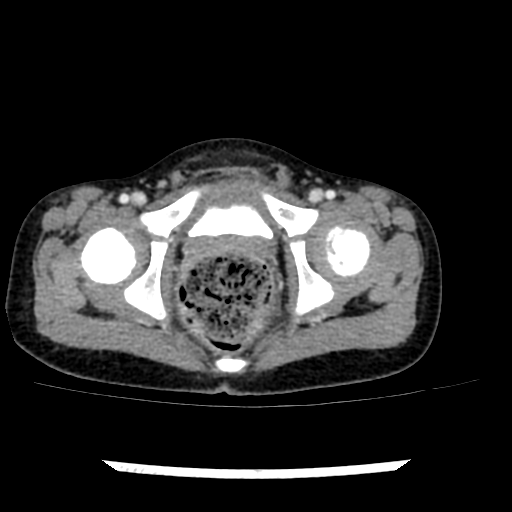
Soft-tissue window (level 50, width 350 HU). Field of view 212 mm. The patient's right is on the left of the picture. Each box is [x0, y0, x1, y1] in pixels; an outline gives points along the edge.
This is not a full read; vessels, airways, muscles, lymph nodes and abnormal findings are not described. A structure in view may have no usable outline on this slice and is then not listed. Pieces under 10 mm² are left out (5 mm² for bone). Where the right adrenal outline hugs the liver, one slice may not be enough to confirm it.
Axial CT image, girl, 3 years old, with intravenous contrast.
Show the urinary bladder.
Outline 225,180 242,180 254,187 274,227 272,244 243,240 190,242 182,238 180,234 182,224 204,196 215,185; 7.5 cm².
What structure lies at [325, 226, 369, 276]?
Left femoral head.
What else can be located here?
- Right femoral head: [81, 228, 135, 283]; 4.0 cm²
- Rectum: outline 222,248 257,256 268,264 275,279 273,304 265,323 249,347 234,355 214,352 190,336 180,325 174,304 176,277 183,263 194,254; 14.7 cm²
- Other bones: outline 153,241 165,242 167,244 159,278 160,296 165,312 165,315 160,319 129,303 124,296 125,289 142,276 150,265 151,243; outline 192,191 198,192 198,195 190,212 181,222 171,229 167,237 155,234 150,231 141,220 141,217 144,214 165,208; [217, 358, 245, 371]; outline 265,194 268,194 282,202 299,208 315,210 317,212 316,220 304,233 289,236 286,229 279,224 271,214 264,199; outline 300,241 304,242 305,257 308,266 329,283 333,292 331,299 303,313 296,311 299,280 295,258 290,246 292,242
- Skin surface: outline 216,138 243,138 270,144 321,168 392,189 421,210 431,225 439,249 442,296 435,333 414,363 382,379 295,394 269,397 193,395 77,379 45,365 19,344 6,314 3,295 16,238 32,208 60,188 128,175 184,146